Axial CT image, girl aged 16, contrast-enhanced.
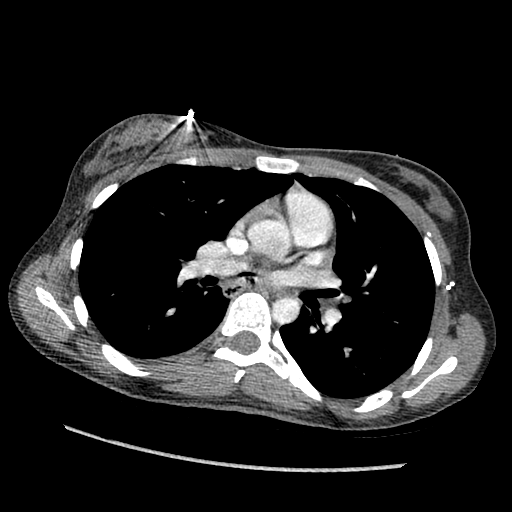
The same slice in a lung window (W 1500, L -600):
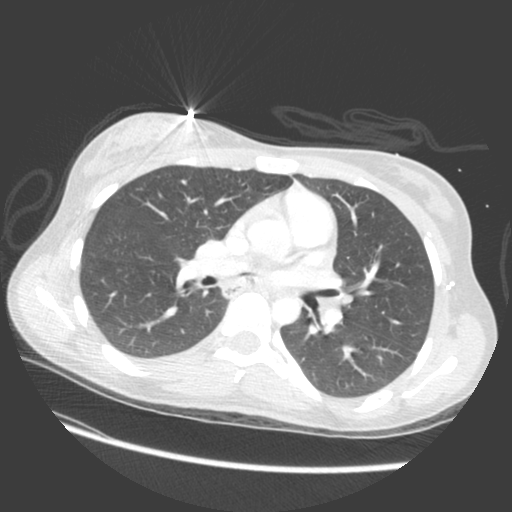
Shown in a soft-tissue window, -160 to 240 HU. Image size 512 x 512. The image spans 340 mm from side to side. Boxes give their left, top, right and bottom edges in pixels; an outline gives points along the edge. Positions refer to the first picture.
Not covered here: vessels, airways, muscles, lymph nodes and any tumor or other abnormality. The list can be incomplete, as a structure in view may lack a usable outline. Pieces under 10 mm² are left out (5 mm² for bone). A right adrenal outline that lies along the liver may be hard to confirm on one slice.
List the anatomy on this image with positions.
[{"structure": "vertebral canal", "location": ["left=230, top=331, right=259, bottom=354"]},
{"structure": "right lung", "location": ["outline (169, 164) (233, 170) (254, 168) (261, 172) (286, 174) (290, 186) (250, 208) (223, 239) (208, 240) (191, 259) (181, 263) (176, 279) (179, 286) (187, 280) (212, 276) (228, 300) (225, 313) (214, 330) (184, 351) (140, 358) (114, 347) (97, 328) (80, 291) (80, 259) (84, 236) (98, 208) (125, 183)"]},
{"structure": "left lung", "location": ["outline (297, 174) (340, 180) (384, 196) (417, 231) (429, 261) (433, 275) (433, 306) (425, 338) (410, 365) (382, 387) (364, 395) (337, 397) (321, 391) (306, 376) (280, 333) (280, 329) (294, 323) (304, 309) (312, 318) (305, 336) (319, 331) (328, 334) (342, 322) (341, 307) (353, 299) (344, 290) (344, 280) (332, 265) (338, 238) (334, 210) (321, 195) (294, 177) with a hole (345, 201) (354, 209) (355, 223) (351, 220) (349, 208) (344, 204) with a hole (375, 261) (378, 270) (366, 287) (370, 294) (362, 296) (358, 293) (358, 286) (365, 278) (363, 269) (368, 270) with a hole (343, 345) (355, 348) (350, 353) (352, 363) (343, 358)"]},
{"structure": "heart", "location": ["outline (296, 190) (310, 192) (322, 199) (333, 215) (335, 244) (326, 284) (321, 288) (280, 288) (258, 272) (235, 271) (224, 248) (231, 228) (262, 202)"]},
{"structure": "esophagus", "location": ["left=222, top=281, right=244, bottom=297"]},
{"structure": "right breast", "location": ["outline (140, 114) (194, 118) (238, 134) (243, 140) (235, 146) (200, 145) (161, 151) (107, 171) (86, 189) (73, 186) (70, 183) (72, 171) (89, 145) (114, 125)"]},
{"structure": "left breast", "location": ["outline (349, 151) (371, 151) (398, 156) (437, 174) (452, 188) (463, 206) (469, 227) (467, 243) (456, 248) (450, 247) (433, 219) (413, 198) (373, 173) (347, 162) (345, 156)"]},
{"structure": "bone", "location": ["outline (37, 287) (40, 287) (52, 296) (57, 305) (71, 322) (74, 327) (73, 329) (71, 329) (53, 309) (44, 305) (39, 300) (35, 290)", "left=70, top=239, right=82, bottom=268", "left=73, top=296, right=87, bottom=325", "outline (113, 184) (117, 185) (115, 190) (99, 205) (93, 207) (93, 202) (96, 196) (104, 188)", "outline (103, 345) (110, 346) (126, 358) (140, 371) (148, 373) (146, 375) (141, 376) (131, 375) (118, 369) (110, 363) (103, 354)", "left=183, top=158, right=195, bottom=164", "outline (251, 292) (259, 294) (265, 300) (269, 310) (269, 347) (286, 364) (288, 362) (272, 341) (274, 334) (278, 332) (284, 347) (319, 394) (318, 400) (296, 387) (288, 376) (281, 377) (263, 362) (239, 366) (214, 355) (221, 347) (242, 355) (249, 355) (259, 348) (260, 339) (250, 330) (243, 329) (231, 336) (222, 333) (222, 327) (233, 302) (242, 294)", "left=234, top=370, right=244, bottom=382", "left=257, top=156, right=297, bottom=172", "left=355, top=178, right=375, bottom=188", "outline (383, 390) (388, 390) (392, 394) (391, 397) (383, 405) (366, 412) (360, 412) (355, 410) (356, 408) (360, 407) (368, 397)", "outline (452, 356) (457, 360) (457, 363) (450, 372) (438, 374) (412, 396) (402, 396) (402, 394) (405, 391) (409, 391) (416, 388) (429, 375) (438, 369) (449, 357)", "outline (430, 338) (432, 342) (430, 352) (420, 369) (416, 373) (412, 374) (412, 370) (418, 354) (425, 342)", "outline (425, 238) (427, 238) (433, 244) (438, 255) (441, 268) (441, 279) (439, 283) (436, 282) (434, 277) (430, 258) (424, 242)"]},
{"structure": "body surface (skin)", "location": ["outline (141, 114) (188, 114) (270, 146) (392, 154) (421, 164) (440, 176) (456, 193) (467, 215) (471, 267) (491, 310) (495, 327) (493, 349) (471, 391) (439, 413) (402, 427) (383, 431) (339, 431) (293, 425) (259, 415) (133, 399) (55, 364) (36, 350) (21, 334) (10, 313) (8, 291) (14, 271) (56, 215) (70, 174) (85, 149) (107, 129)"]}]